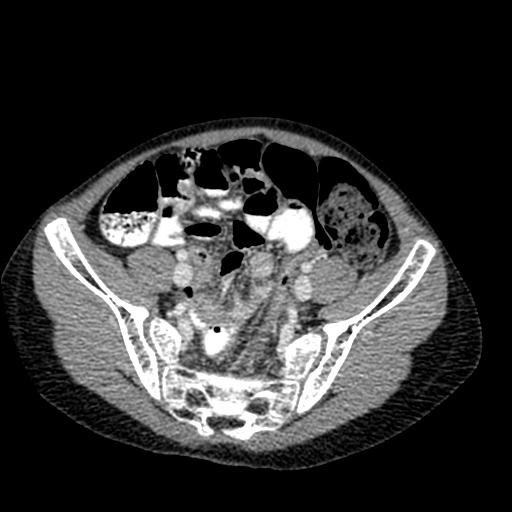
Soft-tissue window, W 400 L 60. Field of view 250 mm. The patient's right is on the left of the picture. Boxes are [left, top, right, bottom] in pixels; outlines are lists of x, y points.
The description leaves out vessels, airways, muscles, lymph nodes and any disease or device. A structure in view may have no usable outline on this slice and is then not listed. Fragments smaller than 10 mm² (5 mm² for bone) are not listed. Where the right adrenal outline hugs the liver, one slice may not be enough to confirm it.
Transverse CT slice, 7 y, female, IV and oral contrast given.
Anatomy:
Small bowel: outline 251,176 266,182 283,200 306,207 312,230 302,244 280,261 266,296 244,319 233,338 217,351 207,354 200,347 196,329 184,313 176,291 176,258 166,247 152,243 151,238 162,198 173,188 185,182 203,188 234,188
Large bowel: outline 242,137 292,144 348,161 369,180 397,233 391,252 367,268 353,265 329,252 302,283 287,318 271,331 264,330 259,324 268,293 292,259 316,234 310,208 281,195 262,175 252,173 227,188 209,188 193,179 169,188 158,200 149,234 135,245 116,244 108,240 101,229 101,210 107,194 145,159 180,146
Bone: outline 59,218 66,221 80,251 105,286 120,299 146,310 147,316 142,323 143,334 156,362 158,396 154,397 140,380 112,309 81,282 54,251 45,228; outline 419,240 428,242 434,249 420,279 401,301 359,330 336,376 309,408 298,409 298,394 280,425 256,431 246,439 227,432 244,424 237,415 210,415 206,424 211,433 204,436 193,423 171,410 162,394 164,370 169,363 150,337 153,320 164,320 180,336 182,347 177,360 185,370 218,377 231,375 244,381 279,381 285,377 286,351 310,334 320,338 319,351 310,368 313,370 319,365 328,339 325,326 347,320 368,306 394,278 with a hole 191,386 205,392 210,403 207,408 190,406 183,399 with a hole 259,395 269,399 270,407 263,414 252,414 245,407
Body surface (skin): outline 248,116 283,118 321,129 346,143 381,170 435,229 471,293 481,325 482,347 477,365 436,408 378,445 306,469 245,468 159,454 113,441 86,429 56,409 38,389 18,349 1,300 1,267 36,218 58,198 116,158 158,135 198,122